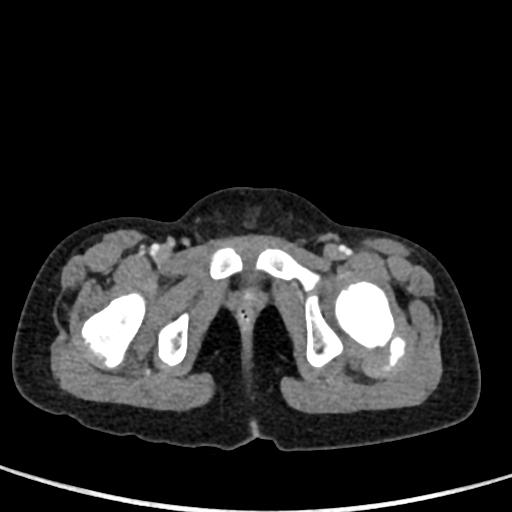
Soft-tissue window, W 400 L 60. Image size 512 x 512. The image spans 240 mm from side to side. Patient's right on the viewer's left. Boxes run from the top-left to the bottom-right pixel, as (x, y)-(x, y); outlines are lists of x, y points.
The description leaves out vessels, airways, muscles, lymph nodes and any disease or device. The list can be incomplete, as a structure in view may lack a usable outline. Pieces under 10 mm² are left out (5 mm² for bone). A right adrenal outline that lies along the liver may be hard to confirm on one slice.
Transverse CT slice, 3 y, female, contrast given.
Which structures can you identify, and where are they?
| Structure | Location |
|---|---|
| Urinary bladder | (239, 271)-(265, 288) |
| Rectum | (236, 305)-(254, 330) |
| Right proximal femur | outline (129, 292) (136, 292) (144, 297) (144, 318) (125, 350) (121, 363) (115, 367) (109, 367) (91, 357) (84, 349) (81, 340) (82, 326) (92, 314) (104, 308) (112, 299) |
| Left proximal femur | outline (360, 280) (372, 282) (383, 288) (394, 320) (393, 332) (389, 339) (400, 336) (405, 342) (405, 353) (392, 370) (382, 369) (389, 362) (389, 341) (378, 348) (364, 347) (345, 333) (336, 321) (334, 304) (340, 290) (347, 284) |
| Other bones | (158, 315)-(187, 365); (210, 248)-(241, 279); outline (268, 249) (280, 250) (286, 253) (299, 265) (317, 277) (315, 284) (310, 289) (307, 289) (297, 278) (284, 279) (259, 268) (257, 266) (258, 258) (262, 252); (306, 296)-(341, 367) |
| Outer skin contour | outline (238, 186) (291, 192) (334, 220) (389, 232) (430, 252) (451, 277) (475, 342) (481, 385) (471, 412) (446, 429) (380, 447) (341, 453) (304, 453) (287, 451) (264, 442) (235, 449) (188, 449) (130, 437) (110, 437) (39, 409) (27, 401) (14, 380) (12, 348) (24, 302) (48, 255) (67, 236) (94, 222) (124, 216) (163, 221) (178, 216) (209, 194) |